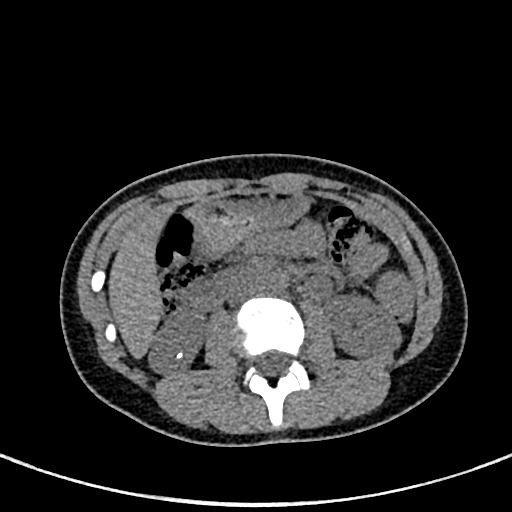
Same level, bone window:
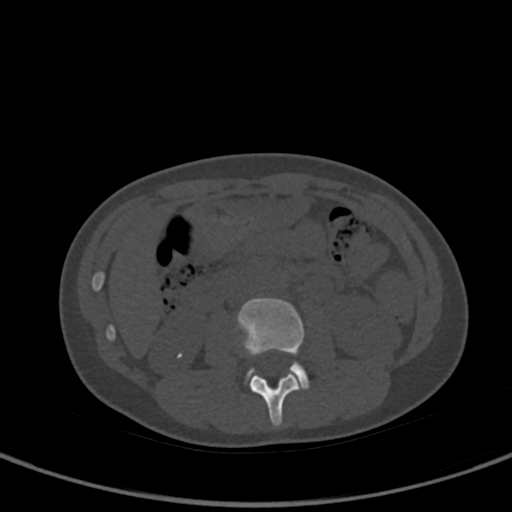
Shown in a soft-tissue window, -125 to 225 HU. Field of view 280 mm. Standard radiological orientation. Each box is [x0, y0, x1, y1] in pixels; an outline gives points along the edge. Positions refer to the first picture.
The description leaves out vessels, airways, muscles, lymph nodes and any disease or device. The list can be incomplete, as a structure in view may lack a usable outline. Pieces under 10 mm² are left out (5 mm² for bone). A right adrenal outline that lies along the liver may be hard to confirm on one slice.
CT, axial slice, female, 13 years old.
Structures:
Liver at outline 171,200 177,200 178,203 161,223 149,260 161,294 159,314 142,356 135,359 122,337 112,306 109,285 111,261 132,224 151,208. Stomach at outline 248,191 294,191 308,196 310,203 302,215 289,225 256,231 215,259 199,255 195,250 197,225 184,207 204,196. The duodenum is at outline 262,255 298,262 305,268 305,273 297,274 284,267 276,266 236,286 224,303 212,312 201,312 188,306 186,294 192,286 244,260. Small intestine at outline 305,215 320,222 326,256 336,266 349,264 371,244 387,244 393,254 383,265 399,267 406,272 414,285 412,296 390,307 377,299 371,283 366,280 356,287 316,298 306,286 309,274 306,264 295,257 257,253 224,262 226,256 246,239 261,232 289,228. Large intestine at outline 175,210 183,212 195,224 196,233 192,250 200,258 212,263 214,269 186,289 184,293 186,309 176,311 162,319 163,294 151,261 160,229; [324, 204, 378, 264]; outline 414,297 415,298 413,303 413,318 409,323 403,323 398,320 394,313 394,310 396,308 406,305. Right kidney: outline 180,312 193,312 200,315 205,321 205,335 198,352 190,362 188,370 174,374 162,374 152,368 149,360 150,347 163,323. Left kidney: outline 335,295 364,296 384,305 392,313 401,330 402,341 399,348 371,357 356,358 338,347 332,338 325,310 326,299. Skeleton at [92, 272, 104, 290]; [106, 325, 115, 340]; outline 254,298 275,298 289,303 294,308 303,327 302,342 295,354 275,348 256,354 249,353 244,346 247,333 238,324 237,317 242,306; outline 295,361 305,371 309,386 306,389 300,388 298,390 291,391 286,395 282,404 281,423 274,425 270,419 265,400 261,395 251,390 249,386 251,377 250,376 247,379 246,375 248,371 253,368 254,371 251,374 255,374 263,378 267,384 274,389 277,387 280,378 285,377 289,373 289,368. Outer skin contour at outline 254,153 314,156 368,172 406,196 445,240 465,291 466,337 451,374 433,394 414,408 379,426 342,437 220,447 191,443 154,431 107,405 81,380 68,354 62,332 60,282 70,246 85,221 108,197 144,176 206,158.